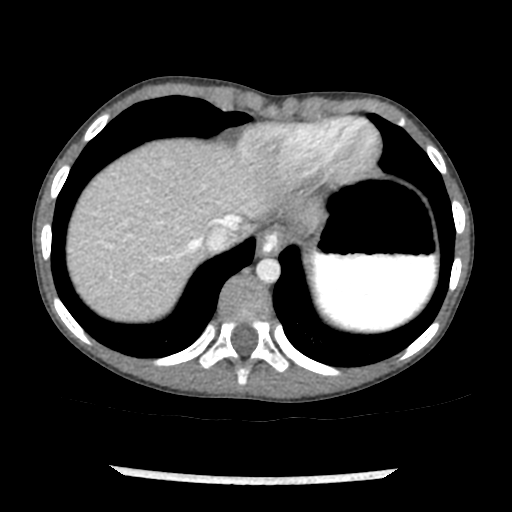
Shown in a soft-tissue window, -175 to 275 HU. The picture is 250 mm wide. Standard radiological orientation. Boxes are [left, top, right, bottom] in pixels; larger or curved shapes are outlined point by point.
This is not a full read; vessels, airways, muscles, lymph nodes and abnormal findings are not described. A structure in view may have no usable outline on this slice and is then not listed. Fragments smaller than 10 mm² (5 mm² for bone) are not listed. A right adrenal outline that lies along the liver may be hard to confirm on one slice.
Axial CT image, 6 y, boy, contrast-enhanced.
Outlined structures:
[{"structure": "spinal canal", "location": ["[231, 325, 258, 354]"]},
{"structure": "right lung", "location": ["outline 167,96 196,98 222,112 241,112 248,118 209,135 185,133 152,137 102,165 79,190 65,224 63,265 73,293 88,311 104,322 118,326 155,326 168,321 176,313 194,275 207,262 249,240 253,244 253,256 223,281 209,320 186,347 167,355 139,357 99,341 64,304 52,272 52,225 58,196 89,142 135,104"]},
{"structure": "heart", "location": ["outline 337,114 367,119 381,136 381,154 370,170 328,185 316,195 299,195 262,182 247,169 236,152 236,134 248,124 308,121"]},
{"structure": "esophagus", "location": ["[257, 229, 285, 255]"]},
{"structure": "liver", "location": ["outline 165,140 227,143 245,170 260,183 287,194 316,197 320,217 310,233 287,211 269,209 258,217 251,232 236,243 243,219 230,211 210,225 204,241 209,254 195,266 163,315 144,322 112,319 94,310 72,280 67,260 70,223 83,191 107,166 134,149"]},
{"structure": "stomach", "location": ["outline 372,175 400,180 422,196 435,230 437,272 429,299 411,319 383,331 358,332 331,324 319,311 311,289 310,260 312,244 322,220 322,193 340,182"]},
{"structure": "bones", "location": ["[41, 225, 51, 258]", "[51, 166, 69, 197]", "outline 55,299 57,299 63,305 78,324 89,343 86,343 76,336 62,321 54,306", "[84, 115, 107, 140]", "outline 210,325 213,327 214,330 213,337 204,349 195,357 184,362 172,365 158,365 155,362 188,348 205,332 208,326", "outline 225,323 234,324 230,333 230,342 237,355 236,357 222,357 206,368 201,364 200,359 218,341 222,325", "[238, 369, 247, 383]", "outline 257,321 266,322 269,325 268,333 271,342 278,353 287,362 287,367 284,370 279,371 263,358 253,358 251,356 258,344 258,332 253,325 254,322", "outline 278,325 281,326 283,334 289,343 296,350 306,357 336,370 338,373 335,375 324,375 306,369 297,364 287,356 275,338 274,332", "outline 434,323 438,325 438,328 429,341 415,353 406,358 401,359 407,351 408,347", "[427, 146, 445, 173]", "[450, 258, 461, 289]", "[452, 201, 465, 233]"]},
{"structure": "skin surface", "location": ["outline 172,76 223,80 273,94 329,91 372,94 401,106 425,127 447,157 465,195 472,221 473,249 469,274 453,313 440,337 423,355 389,377 356,391 316,401 281,403 195,397 160,391 102,365 62,332 44,301 33,246 34,213 44,181 68,143 102,107 138,84"]}]